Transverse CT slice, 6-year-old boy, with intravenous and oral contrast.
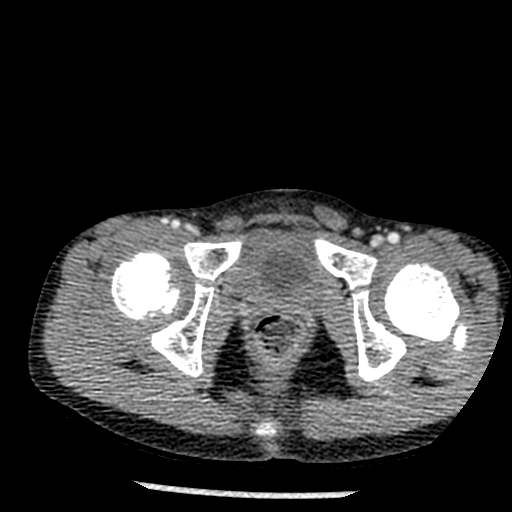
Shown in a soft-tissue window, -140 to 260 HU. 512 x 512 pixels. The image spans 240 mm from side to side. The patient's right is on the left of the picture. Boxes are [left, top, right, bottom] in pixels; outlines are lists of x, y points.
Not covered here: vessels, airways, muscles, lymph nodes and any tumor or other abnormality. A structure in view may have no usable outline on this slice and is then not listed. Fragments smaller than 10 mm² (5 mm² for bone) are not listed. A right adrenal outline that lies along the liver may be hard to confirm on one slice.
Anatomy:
The right femoral head is at outline 143,251 151,251 163,256 173,268 180,283 179,299 172,311 166,317 154,321 124,315 116,306 112,294 113,279 120,265 131,255; 8.4 cm². Urinary bladder: outline 262,229 272,232 302,230 308,233 314,241 322,268 337,288 336,296 321,302 302,303 273,298 257,291 239,291 227,287 226,278 238,263 246,243; 12.8 cm². Rectum: outline 255,307 301,310 311,318 313,324 311,337 293,369 289,384 280,392 266,390 252,373 245,323 248,314; 9.6 cm². Left proximal femur at outline 412,263 427,263 440,270 445,275 457,304 459,312 448,335 441,341 431,341 401,331 386,313 384,300 388,286 401,269; [453, 322, 470, 351]; 10.5 cm². The other bones are at outline 197,283 205,288 212,287 214,289 202,335 202,371 197,376 191,376 177,368 155,349 151,344 151,336 173,322 183,320 186,317 193,305 195,285; [184, 241, 241, 280]; [257, 424, 275, 433]; outline 318,239 325,240 347,250 365,254 374,258 376,261 371,273 370,281 367,284 360,284 351,289 345,278 335,276 327,270 321,263 317,254 315,241; outline 366,290 368,291 367,306 374,320 391,334 400,338 405,344 405,353 395,365 387,373 371,381 366,381 358,374 358,346 353,321 352,295. The skin surface is at outline 274,188 314,190 376,216 458,230 489,245 510,265 510,301 491,355 465,402 435,437 411,451 348,463 207,460 160,451 116,435 57,403 39,388 28,364 31,323 48,270 70,240 94,224 119,214 201,206.